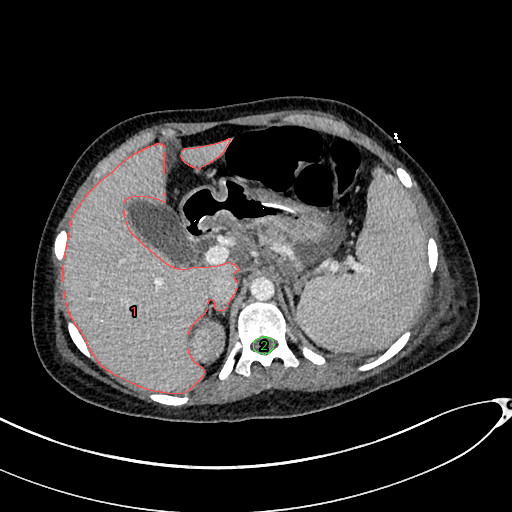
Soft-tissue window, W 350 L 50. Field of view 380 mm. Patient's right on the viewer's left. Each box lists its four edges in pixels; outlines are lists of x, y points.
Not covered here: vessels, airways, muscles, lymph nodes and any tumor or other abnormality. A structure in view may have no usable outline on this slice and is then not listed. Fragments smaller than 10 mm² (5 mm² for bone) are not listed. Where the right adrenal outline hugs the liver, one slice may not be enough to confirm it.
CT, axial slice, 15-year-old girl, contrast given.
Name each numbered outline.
1: liver
2: vertebral canal
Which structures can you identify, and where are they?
Liver: outline (156, 143) (165, 147) (165, 202) (146, 196) (126, 199) (123, 209) (129, 230) (175, 268) (208, 267) (225, 262) (231, 262) (238, 268) (233, 274) (237, 288) (227, 307) (217, 310) (210, 299) (205, 313) (188, 332) (188, 352) (204, 372) (183, 393) (149, 390) (102, 367) (70, 317) (63, 291) (62, 265) (74, 211) (86, 194) (121, 162); outline (228, 138) (230, 140) (224, 151) (218, 157) (199, 169) (185, 163) (180, 156) (181, 151) (184, 148) (194, 148) (214, 144); area 132.0 cm²
Gallbladder: outline (135, 198) (153, 200) (174, 211) (199, 255) (198, 260) (193, 265) (176, 266) (168, 262) (137, 236) (130, 226) (126, 214) (126, 203); area 16.7 cm²
Stomach: outline (222, 176) (235, 178) (283, 200) (327, 212) (333, 220) (331, 236) (322, 243) (309, 244) (272, 226) (250, 228) (185, 222) (178, 212) (180, 198) (198, 185) (215, 186); area 32.4 cm²
Duodenum: outline (185, 224) (191, 226) (216, 226) (220, 229) (215, 234) (206, 239) (201, 241) (194, 241) (188, 233) (184, 225); area 2.3 cm²
Right kidney: outline (204, 319) (215, 319) (219, 321) (223, 326) (225, 333) (225, 345) (221, 354) (215, 361) (206, 365) (197, 361) (190, 350) (190, 337) (192, 332) (194, 328); area 7.3 cm²
Large bowel: outline (276, 124) (304, 126) (359, 146) (361, 170) (353, 197) (345, 207) (337, 210) (314, 207) (247, 181) (226, 169) (225, 153) (238, 133); area 47.7 cm²
Vertebral canal: outline (264, 336) (271, 338) (274, 344) (273, 348) (268, 353) (265, 354) (259, 353) (253, 349) (254, 340)
Pancreas: outline (264, 227) (269, 227) (277, 230) (289, 238) (292, 241) (293, 246) (287, 247) (277, 242) (260, 244) (259, 228); area 2.6 cm²
Left adrenal: outline (285, 283) (288, 283) (290, 287) (294, 313) (297, 322) (296, 324) (284, 288); area 1.0 cm²
Spleen: outline (377, 169) (390, 172) (400, 181) (419, 218) (426, 255) (425, 296) (413, 321) (392, 339) (363, 351) (330, 351) (305, 333) (296, 315) (297, 305) (304, 288) (313, 278) (332, 272) (354, 274) (359, 270) (356, 243) (366, 217) (370, 183); area 76.4 cm²
Bone: outline (63, 231) (66, 234) (65, 248) (61, 258) (58, 258) (54, 250) (54, 245) (56, 238); outline (71, 323) (77, 329) (84, 341) (89, 353) (88, 356) (82, 352) (73, 341) (68, 329) (68, 326); outline (154, 394) (164, 394) (179, 398) (185, 397) (187, 398) (187, 400) (184, 403) (178, 405) (169, 405) (154, 400) (151, 397); outline (257, 302) (271, 304) (281, 313) (286, 329) (285, 342) (297, 361) (297, 365) (286, 365) (281, 357) (276, 356) (266, 366) (256, 359) (253, 360) (249, 365) (248, 375) (238, 373) (236, 367) (242, 356) (243, 347) (241, 346) (233, 355) (231, 371) (225, 378) (221, 379) (219, 373) (228, 356) (236, 343) (242, 343) (238, 333) (240, 314) (247, 306) with a hole (260, 335) (272, 337) (278, 341) (278, 346) (267, 355) (259, 354) (250, 349) (249, 345); outline (304, 348) (307, 348) (321, 356) (324, 360) (323, 363) (315, 364) (308, 359) (303, 353); outline (406, 333) (409, 334) (407, 341) (391, 357) (369, 369) (360, 369) (362, 366) (378, 359); left=397, top=168, right=411, bottom=187; outline (430, 239) (434, 241) (437, 249) (437, 262) (433, 271) (430, 268) (428, 261) (428, 242)
Body surface (skin): outline (284, 96) (325, 98) (355, 108) (393, 136) (426, 173) (459, 228) (477, 279) (479, 308) (467, 339) (437, 361) (398, 381) (337, 407) (298, 417) (228, 423) (161, 421) (109, 411) (75, 396) (50, 375) (38, 356) (32, 334) (32, 285) (46, 221) (77, 160) (104, 132) (134, 116) (162, 110) (215, 108)